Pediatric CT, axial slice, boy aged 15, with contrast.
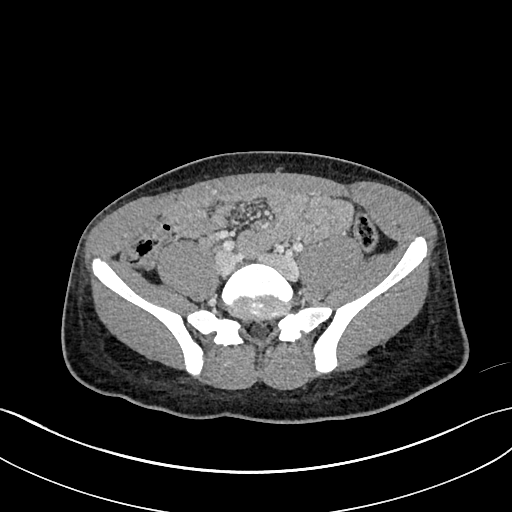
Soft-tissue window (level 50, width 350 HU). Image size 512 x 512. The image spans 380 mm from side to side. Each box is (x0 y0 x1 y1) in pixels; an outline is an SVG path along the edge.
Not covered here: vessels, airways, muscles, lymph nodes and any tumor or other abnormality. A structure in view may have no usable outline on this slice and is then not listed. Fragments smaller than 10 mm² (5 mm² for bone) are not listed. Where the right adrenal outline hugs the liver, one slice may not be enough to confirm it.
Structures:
Large intestine: outline M159 218L168 221L171 224L174 233L172 238L160 247L154 268L140 270L123 264L119 259L120 252L143 234Z; (353 210 378 253)
Small intestine: outline M259 184L288 192L347 200L355 208L351 225L346 232L312 242L297 238L281 239L250 258L236 251L238 235L256 220L273 221L276 218L262 195L249 199L241 209L231 213L220 229L197 238L175 239L173 224L162 215L178 204L218 195H237Z
Bones: outline M95 259H99L107 264L116 275L141 298L151 304L176 313L181 317L183 325L191 339L202 351L201 359L203 362L199 373L193 374L186 369L184 355L178 341L159 319L147 310L127 300L99 279L92 267Z; outline M201 310H205L212 313L219 320L227 319L237 322L239 324L237 332L242 340L241 343L227 345H224L222 343H216L214 341V338L217 333L215 330L208 333H203L188 321V316L190 314Z; (222 264 292 304); outline M316 307H328L331 310V313L309 331L306 332L300 330V336L293 341H284L279 338L281 329L278 326V324L282 319L288 314L295 315L303 309Z; outline M418 237L423 238L426 243V254L424 257L412 270L373 298L349 321L336 346L335 367L327 372L319 371L315 365L314 347L332 322L336 310L356 300L380 284L395 268L410 244Z
Skin surface: outline M255 151L303 152L348 160L387 174L424 197L443 229L467 336V360L454 376L404 403L370 415L308 423H269L238 417H181L99 393L72 375L62 352V314L76 248L92 219L127 192L169 170L209 156Z